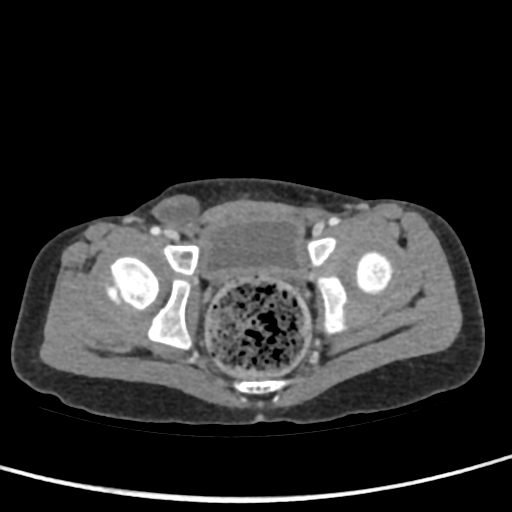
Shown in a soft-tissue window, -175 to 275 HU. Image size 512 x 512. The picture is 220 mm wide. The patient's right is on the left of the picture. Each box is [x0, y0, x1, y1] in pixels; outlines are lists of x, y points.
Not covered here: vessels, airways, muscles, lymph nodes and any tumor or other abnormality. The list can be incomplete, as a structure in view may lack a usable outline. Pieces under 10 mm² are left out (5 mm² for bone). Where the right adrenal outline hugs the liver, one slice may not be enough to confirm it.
CT, axial slice, 3-year-old boy, contrast given.
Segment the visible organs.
[{"structure": "urinary bladder", "location": ["outline 266,214 292,217 303,225 303,277 265,271 204,275 202,249 206,229 212,223"], "area": "10.6 cm²"},
{"structure": "rectum", "location": ["outline 252,273 275,276 292,285 304,299 311,315 309,348 302,360 281,377 234,377 213,362 206,348 203,324 215,293 229,281"], "area": "17.3 cm²"},
{"structure": "gonad (testis)", "location": ["[153, 195, 198, 225]"], "area": "2.0 cm²"},
{"structure": "right femoral head", "location": ["[106, 257, 158, 309]"], "area": "3.7 cm²"},
{"structure": "left proximal femur", "location": ["[356, 251, 391, 293]"], "area": "2.3 cm²"},
{"structure": "other bones", "location": ["outline 175,280 182,280 189,285 184,308 185,329 190,342 190,345 187,348 154,341 148,335 148,331 154,318 166,306 170,299", "[164, 245, 198, 274]", "[236, 380, 284, 394]", "[308, 238, 335, 265]", "[318, 277, 345, 332]"]},
{"structure": "skin surface", "location": ["outline 211,178 282,180 353,196 402,200 434,212 458,237 475,279 484,324 483,353 475,372 456,388 388,411 314,424 248,426 189,426 118,420 75,409 25,383 12,362 12,339 28,274 43,247 73,226 127,212 177,184"]}]